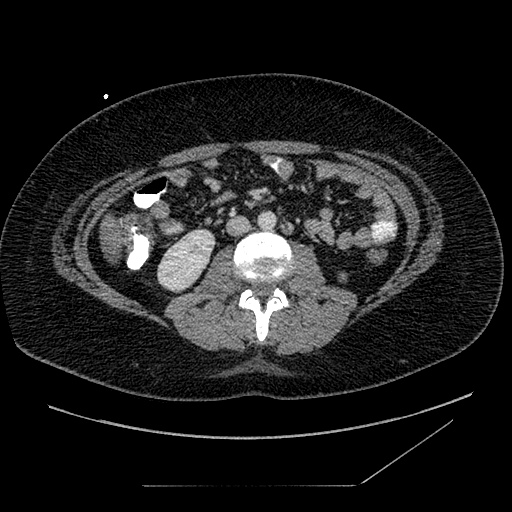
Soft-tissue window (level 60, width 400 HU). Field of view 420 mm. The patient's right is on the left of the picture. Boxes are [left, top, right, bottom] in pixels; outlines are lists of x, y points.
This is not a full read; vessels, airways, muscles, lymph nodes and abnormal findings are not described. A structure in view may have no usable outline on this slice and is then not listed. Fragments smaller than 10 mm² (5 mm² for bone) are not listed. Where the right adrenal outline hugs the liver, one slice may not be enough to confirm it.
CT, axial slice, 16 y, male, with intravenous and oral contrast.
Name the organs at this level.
Liver, small intestine, large intestine, right kidney and left kidney.
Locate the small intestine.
Outline 185,167 190,169 190,174 186,184 181,187 172,183 164,193 164,201 166,205 174,214 181,218 182,228 177,233 166,233 158,224 153,211 154,203 152,202 149,206 142,207 137,205 132,197 135,192 151,178 167,171; [202, 158, 220, 170]; [265, 155, 294, 181]; outline 326,158 356,168 382,185 391,199 397,217 397,230 392,241 341,249 308,229 307,222 320,221 321,213 327,209 332,211 333,226 339,234 363,229 371,220 369,203 344,181 338,177 324,180 317,178 316,164.
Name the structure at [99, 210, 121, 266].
Liver.
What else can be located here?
Large intestine: [118, 210, 154, 271]; [365, 247, 388, 264]
Right kidney: [157, 229, 214, 292]
Left kidney: [337, 272, 348, 283]
Skeleton: [234, 232, 291, 264]; outline 277,289 285,295 287,303 286,305 275,310 271,314 267,325 267,333 263,339 259,339 256,332 255,314 250,309 243,307 240,304 240,297 243,292 249,290 252,296 258,301 259,308 263,312 266,309 267,303 274,296 274,291; [246, 271, 255, 277]
Outer skin contour: outline 266,72 314,76 367,92 422,124 462,160 485,194 503,252 501,293 483,332 452,358 399,381 359,393 308,401 281,401 262,395 209,403 143,399 73,377 24,353 14,338 2,296 1,227 18,192 45,154 68,131 113,102 178,82